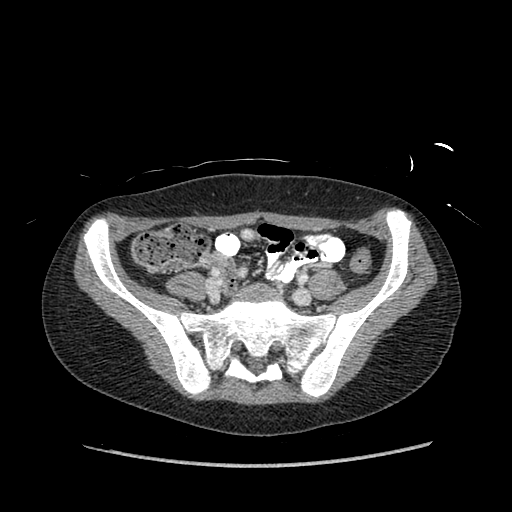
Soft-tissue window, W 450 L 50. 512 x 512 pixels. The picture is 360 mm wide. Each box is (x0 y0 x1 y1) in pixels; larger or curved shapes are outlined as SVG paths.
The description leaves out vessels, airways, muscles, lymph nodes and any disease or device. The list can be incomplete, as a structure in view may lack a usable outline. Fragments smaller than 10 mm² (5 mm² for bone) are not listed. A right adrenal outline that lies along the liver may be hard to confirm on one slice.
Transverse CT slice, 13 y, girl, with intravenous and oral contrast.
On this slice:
The small intestine is at (215 232 239 255); (237 263 248 279); outline M263 222L285 226L298 236L319 232L330 233L343 242L344 254L334 262L317 260L302 263L287 282L270 281L265 277L266 242L262 239L246 241L240 236V231L243 228H255Z; about 19.8 cm² on this slice. The large intestine is at outline M177 223L188 224L205 232L211 239L210 249L233 261L237 288L231 296L223 295L220 270L214 264L180 271L153 272L141 267L133 259L130 245L135 236L147 230H158Z; (349 247 371 273); about 22.1 cm² on this slice. Skeleton at outline M397 210L411 223L406 275L398 288L376 306L358 328L340 360L331 385L316 397L305 392L301 382L308 366L324 350V342L313 349L301 369L290 371L286 346L279 339H274L263 355H253L237 339L230 345L229 353L221 364L214 369L208 363L203 332L184 328L209 377L204 390L195 394L189 392L178 379L163 336L140 310L111 291L100 279L84 240L92 224L96 220H104L108 229L109 260L122 285L147 306L178 318L184 312L216 314L235 301L259 303L275 300L301 316L332 314L336 320L341 313L364 307L384 284L394 257V239L386 218L389 212Z; outline M233 359H236L255 376L264 373L267 370L268 366L276 363L281 371V377L279 379H261L252 382L235 376L226 375V372Z. The outer skin contour is at outline M227 173L323 176L352 182L400 197L431 223L451 257L461 301L447 353L425 383L390 407L356 421L288 435L250 437L195 427L128 405L88 387L61 364L44 329L42 291L52 259L76 219L106 198Z.